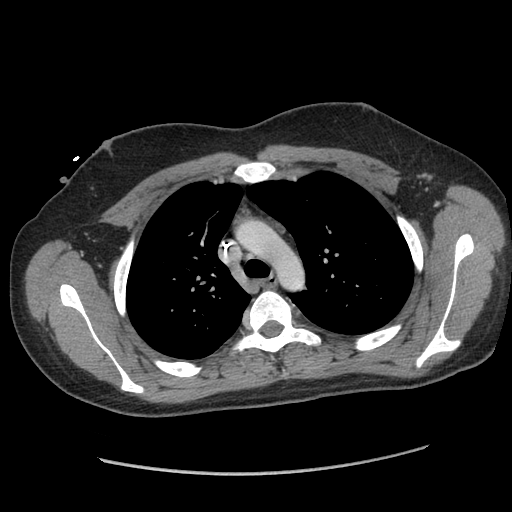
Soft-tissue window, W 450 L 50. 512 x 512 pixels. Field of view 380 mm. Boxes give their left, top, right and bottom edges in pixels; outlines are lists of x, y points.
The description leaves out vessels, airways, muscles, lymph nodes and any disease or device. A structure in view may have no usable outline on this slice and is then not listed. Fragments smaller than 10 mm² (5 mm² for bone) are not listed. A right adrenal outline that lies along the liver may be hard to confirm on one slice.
Axial CT image, 16 y, boy, with intravenous contrast.
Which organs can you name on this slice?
Right lung, left lung, esophagus and spinal canal.
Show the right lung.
Outline (196, 182) (208, 182) (214, 186) (236, 184) (241, 189) (239, 203) (217, 244) (217, 257) (249, 296) (249, 301) (235, 330) (215, 350) (203, 357) (187, 359) (155, 349) (140, 335) (128, 314) (126, 286) (134, 255) (150, 219) (175, 192) with a hole (216, 210) (218, 212) (208, 224) (208, 235) (202, 248) (199, 239) (205, 220) with a hole (197, 275) (206, 280) (204, 285) (199, 286) (195, 281) with a hole (213, 285) (216, 287) (214, 298) (208, 291).
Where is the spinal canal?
Outline (269, 322) (276, 322) (280, 327) (279, 332) (273, 336) (267, 335) (263, 331) (264, 325).
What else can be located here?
Left lung: outline (315, 172) (330, 172) (346, 178) (372, 196) (399, 229) (411, 257) (413, 280) (407, 298) (386, 323) (365, 333) (332, 331) (311, 321) (302, 312) (291, 297) (308, 289) (304, 262) (294, 236) (247, 193) (251, 186) (261, 182) (296, 182)
Esophagus: left=261, top=273, right=277, bottom=288
Bones: outline (63, 284) (70, 285) (76, 291) (95, 335) (100, 342) (109, 350) (115, 361) (126, 373) (130, 380) (133, 383) (141, 386) (141, 392) (128, 391) (122, 389) (122, 376) (119, 370) (110, 356) (94, 339) (85, 318) (75, 308) (71, 306) (65, 306) (61, 302) (59, 290); outline (130, 243) (132, 243) (133, 249) (125, 281) (124, 311) (123, 313) (120, 313) (116, 307) (114, 298) (114, 278) (118, 263); outline (158, 361) (170, 363) (178, 361) (186, 362) (195, 368) (199, 368) (199, 370) (192, 376) (176, 376) (161, 369) (156, 363); outline (264, 162) (270, 164) (275, 169) (267, 178) (251, 182) (246, 181) (240, 175) (235, 173) (238, 167) (243, 164); outline (265, 292) (277, 294) (289, 306) (291, 325) (294, 328) (301, 328) (311, 332) (319, 338) (319, 342) (316, 344) (307, 344) (303, 341) (292, 341) (284, 344) (275, 351) (268, 351) (258, 347) (245, 347) (241, 350) (238, 348) (237, 345) (246, 336) (257, 332) (267, 339) (279, 335) (284, 328) (281, 323) (274, 319) (267, 319) (256, 330) (250, 325) (250, 310) (258, 297); outline (394, 326) (399, 327) (397, 332) (390, 339) (381, 345) (369, 350) (361, 350) (357, 347) (359, 340) (364, 336); outline (399, 217) (405, 220) (413, 228) (418, 237) (422, 249) (423, 259) (421, 269) (417, 267) (412, 257) (406, 238) (398, 223); outline (464, 234) (468, 234) (471, 237) (474, 247) (472, 252) (462, 258) (457, 266) (455, 272) (454, 296) (449, 311) (443, 321) (444, 336) (449, 341) (457, 340) (459, 341) (459, 343) (455, 348) (451, 350) (439, 351) (430, 355) (418, 366) (416, 364) (417, 359) (431, 342) (444, 319) (454, 280) (455, 244) (458, 239)
Skin surface: outline (324, 102) (368, 104) (467, 156) (499, 188) (510, 219) (510, 293) (493, 348) (482, 362) (439, 381) (408, 389) (360, 391) (295, 403) (169, 417) (125, 415) (86, 403) (60, 389) (38, 368) (22, 345) (12, 320) (12, 249) (20, 230) (57, 192) (81, 161) (108, 139) (146, 126) (180, 122) (241, 128) (286, 110)